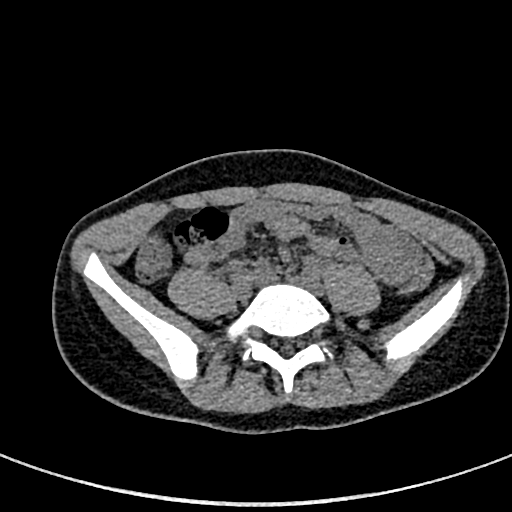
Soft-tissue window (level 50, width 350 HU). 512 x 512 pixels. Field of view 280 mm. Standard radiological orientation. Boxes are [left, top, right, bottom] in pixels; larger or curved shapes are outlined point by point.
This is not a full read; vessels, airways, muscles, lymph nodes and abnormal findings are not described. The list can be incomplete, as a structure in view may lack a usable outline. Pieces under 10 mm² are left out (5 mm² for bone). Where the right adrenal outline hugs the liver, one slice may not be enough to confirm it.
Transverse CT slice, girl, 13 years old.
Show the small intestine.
Outline 253,200 360,208 408,234 420,246 421,258 414,273 397,287 351,261 333,265 314,278 302,270 300,255 312,251 306,246 303,236 289,243 291,262 286,264 277,256 273,240 264,226 257,223 245,237 247,247 232,256 266,255 274,266 273,275 267,283 237,285 184,261 189,251 222,240 230,232 232,211.
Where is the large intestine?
Outline 208,205 217,206 230,213 226,233 211,243 176,253 169,272 162,279 153,283 139,281 135,275 135,263 142,239 149,233 165,230; outline 425,253 427,253 431,257 434,264 434,271 427,286 424,289 418,291 397,294 397,290 415,275.
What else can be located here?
- Skeleton: outline 92,254 96,255 110,278 126,295 151,314 183,332 191,340 197,349 195,355 196,370 193,377 188,379 178,377 172,371 164,351 149,331 105,289 84,273; outline 277,285 300,288 312,295 326,311 327,319 296,335 277,335 258,325 251,324 234,337 230,333 230,328 257,295 264,288; outline 249,339 266,345 285,360 292,358 297,353 315,344 321,350 323,359 320,361 310,362 301,367 293,376 291,390 286,391 284,388 282,376 274,367 265,361 255,359 250,353 247,358 244,358 244,354 251,347 247,341; outline 458,282 461,284 460,297 452,314 445,322 414,351 400,357 389,358 387,344 397,334 427,313
- Outer skin contour: outline 260,149 300,150 329,158 455,210 480,226 497,246 510,273 510,327 488,366 462,387 412,407 343,427 265,434 234,433 142,415 118,407 84,386 60,355 51,318 54,273 69,231 95,208 174,168 217,154